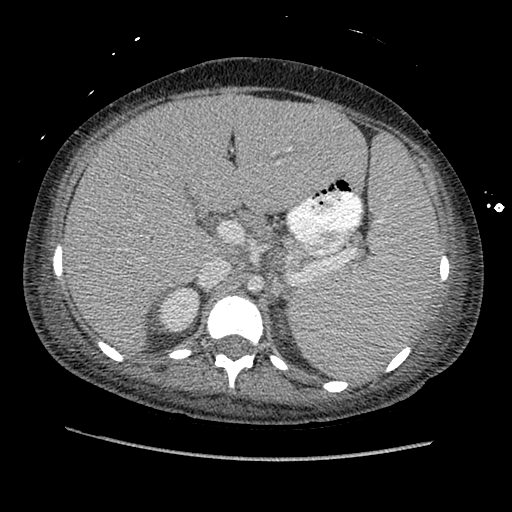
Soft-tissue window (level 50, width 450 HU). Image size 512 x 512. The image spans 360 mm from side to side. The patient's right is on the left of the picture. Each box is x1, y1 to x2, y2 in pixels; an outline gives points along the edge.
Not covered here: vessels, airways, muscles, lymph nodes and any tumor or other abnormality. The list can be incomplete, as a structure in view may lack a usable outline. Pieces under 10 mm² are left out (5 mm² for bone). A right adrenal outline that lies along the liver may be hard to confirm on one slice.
Axial CT, 12 y, girl, IV and oral contrast given.
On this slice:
| Organ or tissue | Where |
|---|---|
| Liver | outline [214, 95, 245, 95, 318, 104, 343, 114, 358, 128, 367, 145, 364, 187, 359, 191, 345, 178, 337, 177, 283, 211, 261, 212, 240, 206, 206, 215, 202, 220, 203, 227, 219, 253, 208, 259, 190, 282, 168, 289, 151, 304, 148, 312, 149, 342, 146, 345, 135, 350, 122, 349, 105, 340, 89, 325, 66, 283, 63, 235, 74, 191, 100, 148, 131, 120, 162, 104] |
| Right kidney | outline [183, 287, 191, 288, 196, 292, 198, 296, 197, 309, 191, 323, 185, 330, 181, 332, 170, 332, 163, 329, 159, 324, 159, 309, 164, 299, 172, 291] |
| Spinal canal | outline [231, 335, 241, 336, 245, 339, 247, 343, 246, 353, 237, 359, 230, 359, 219, 349, 220, 341, 223, 338] |
| Pancreas | outline [239, 210, 253, 212, 261, 216, 274, 229, 275, 235, 269, 240, 262, 239, 256, 232, 251, 231, 241, 223, 237, 217, 237, 213] |
| Left adrenal gland | x1=270 y1=280 x2=284 y2=295 |
| Stomach | outline [338, 179, 347, 181, 359, 193, 363, 201, 363, 215, 351, 237, 339, 250, 329, 255, 315, 256, 292, 238, 285, 225, 285, 215, 288, 210] |
| Spleen | outline [382, 131, 393, 134, 406, 146, 433, 206, 440, 242, 438, 282, 420, 329, 384, 369, 368, 379, 346, 380, 327, 375, 308, 362, 292, 332, 286, 301, 298, 286, 352, 266, 367, 255, 366, 184, 370, 145, 374, 136] |
| Skeleton | outline [58, 246, 60, 246, 62, 251, 62, 271, 59, 276, 56, 274, 53, 265, 53, 258]; outline [101, 341, 113, 348, 122, 357, 122, 359, 120, 361, 117, 361, 107, 355, 98, 344]; x1=169 y1=349 x2=190 y2=359; outline [227, 296, 244, 298, 252, 303, 259, 312, 262, 332, 255, 344, 237, 333, 231, 333, 218, 338, 211, 336, 207, 323, 210, 312, 219, 300]; outline [219, 354, 223, 354, 231, 361, 238, 360, 245, 355, 253, 356, 252, 365, 247, 368, 242, 368, 237, 373, 232, 387, 229, 384, 226, 370, 223, 367, 217, 366, 215, 364, 216, 356]; x1=270 y1=355 x2=287 y2=370; outline [330, 381, 344, 381, 347, 385, 338, 392, 331, 392, 324, 387, 324, 384]; outline [406, 347, 410, 350, 405, 359, 398, 366, 387, 371, 386, 368, 389, 363, 397, 354]; x1=439 y1=256 x2=449 y2=280 |
| Outer skin contour | outline [238, 56, 310, 64, 376, 90, 402, 108, 428, 133, 465, 190, 475, 215, 483, 256, 483, 291, 477, 322, 459, 356, 398, 403, 345, 419, 301, 425, 244, 425, 194, 419, 134, 403, 84, 381, 48, 352, 34, 329, 24, 297, 24, 249, 38, 191, 58, 150, 81, 124, 125, 94, 178, 70] |